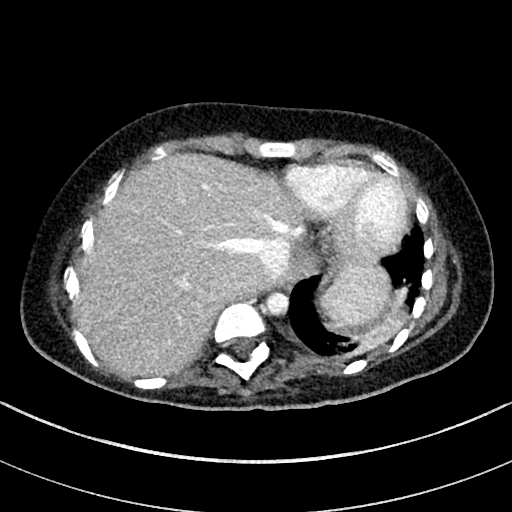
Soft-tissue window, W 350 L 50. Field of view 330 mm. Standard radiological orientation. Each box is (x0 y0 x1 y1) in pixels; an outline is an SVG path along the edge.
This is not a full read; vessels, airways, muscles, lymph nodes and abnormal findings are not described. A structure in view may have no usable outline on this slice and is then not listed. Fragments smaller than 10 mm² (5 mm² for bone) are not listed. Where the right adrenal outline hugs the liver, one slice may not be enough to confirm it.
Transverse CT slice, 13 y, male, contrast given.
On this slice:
Liver at outline M186 154L227 160L273 179L305 220V229L283 269L282 280L268 289L226 301L203 345L186 364L160 375L126 373L101 359L84 335L77 310L81 266L90 249L99 215L127 179L153 162Z. The spinal canal is at (232 337 254 357). Heart: outline M338 159L366 162L383 170L398 182L405 193L409 220L400 241L380 257L366 261H347L338 257L322 230L300 210L284 187L282 173L289 164Z. The stomach is at (285 248 321 279). The left lung is at outline M303 280H311L314 284L313 304L321 323L326 330L340 338L338 347L332 353L320 354L315 352L296 335L290 325L288 319L290 295L294 287Z; outline M415 228H419L423 235L424 260L420 284L417 291L413 292L407 284H395L392 281L384 261L402 248L404 240Z. The spleen is at outline M353 266H372L383 270L389 279L390 292L384 307L377 315L359 323H344L327 316L321 308L320 300L337 274L343 269Z. Bones at (66 270 77 295); outline M77 332L80 333L85 339L95 362L94 363L91 362L80 350L76 342Z; (82 222 92 249); (104 179 118 202); (136 378 164 388); (158 149 163 155); (216 304 263 341); outline M262 343L265 344L267 347V356L255 367L247 378H244L230 367L217 361V358L223 354L235 362H247L251 359L253 351Z; (260 144 293 155); (345 360 365 373); (375 155 396 174); (391 330 407 350); (413 298 424 316); (417 202 427 221); (422 271 431 288); (424 241 432 256). The skin surface is at outline M190 102L349 110L400 122L431 138L449 157L467 185L491 245L493 300L487 320L470 348L455 362L432 375L362 401L314 409L239 413L182 409L121 397L78 379L40 355L22 326L20 293L30 247L48 206L77 166L112 133L154 110Z.